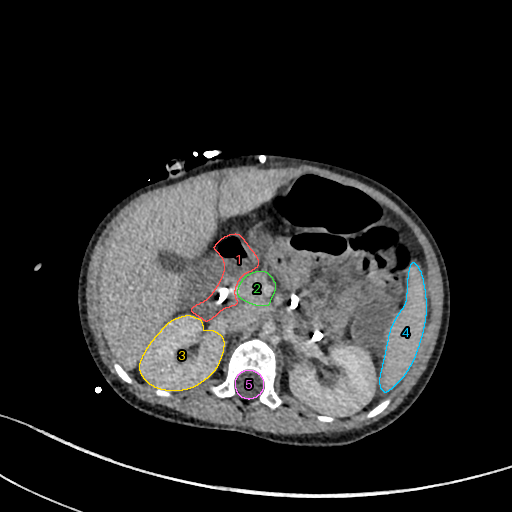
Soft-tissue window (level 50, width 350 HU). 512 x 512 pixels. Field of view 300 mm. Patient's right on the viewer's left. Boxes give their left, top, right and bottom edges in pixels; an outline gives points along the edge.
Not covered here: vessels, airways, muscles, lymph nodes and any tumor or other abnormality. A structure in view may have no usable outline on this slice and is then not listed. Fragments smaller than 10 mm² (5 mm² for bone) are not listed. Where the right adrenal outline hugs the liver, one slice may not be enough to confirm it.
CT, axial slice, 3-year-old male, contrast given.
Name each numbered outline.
1: duodenum
2: pancreas
3: right kidney
4: spleen
5: spinal canal
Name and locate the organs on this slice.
- Spinal canal: outline (244, 370) (253, 370) (260, 374) (263, 379) (263, 389) (260, 394) (256, 397) (249, 399) (244, 398) (241, 397) (236, 391) (235, 379) (237, 375)
- Liver: outline (282, 168) (294, 168) (297, 173) (280, 185) (261, 206) (221, 220) (213, 242) (197, 258) (188, 259) (169, 246) (153, 251) (151, 261) (158, 269) (181, 278) (179, 293) (172, 315) (149, 339) (135, 366) (126, 370) (109, 348) (99, 319) (100, 265) (115, 227) (139, 204) (167, 190) (244, 171)
- Gallbladder: outline (163, 248) (173, 250) (185, 259) (188, 267) (184, 273) (180, 275) (169, 273) (155, 263) (153, 258) (154, 254) (158, 250)
- Spleen: outline (412, 262) (421, 271) (425, 289) (426, 315) (423, 332) (415, 357) (408, 370) (391, 389) (384, 392) (379, 384) (380, 372) (390, 328) (406, 300) (408, 271)
- Stomach: outline (256, 228) (263, 228) (267, 230) (271, 234) (272, 238) (270, 244) (266, 248) (259, 251) (254, 249) (247, 239) (247, 234) (251, 230)
- Pancreas: outline (255, 271) (267, 272) (275, 282) (275, 290) (268, 305) (255, 305) (249, 303) (241, 299) (237, 294) (237, 289) (242, 279) (246, 275)
- Duodenum: outline (235, 233) (239, 234) (254, 252) (258, 259) (258, 265) (245, 273) (237, 282) (234, 291) (237, 303) (224, 308) (211, 319) (205, 321) (193, 313) (191, 308) (205, 300) (212, 293) (222, 276) (224, 263) (213, 247) (224, 236)
- Small intestine: outline (302, 231) (344, 236) (352, 252) (371, 256) (380, 253) (388, 261) (378, 295) (355, 311) (349, 322) (347, 338) (333, 341) (325, 347) (298, 333) (289, 313) (276, 303) (278, 282) (263, 262) (265, 252) (278, 235)
- Large intestine: outline (209, 250) (214, 252) (221, 259) (222, 270) (218, 281) (206, 297) (194, 303) (185, 310) (177, 312) (176, 309) (182, 290) (183, 278) (190, 269) (190, 263) (200, 258); outline (302, 172) (315, 172) (341, 180) (372, 195) (385, 207) (409, 246) (411, 259) (405, 271) (401, 301) (387, 328) (379, 363) (366, 347) (351, 338) (350, 327) (356, 313) (380, 296) (390, 261) (381, 252) (353, 251) (345, 235) (321, 229) (295, 228) (273, 213) (270, 201) (283, 185)
- Right kidney: outline (185, 315) (200, 319) (204, 330) (213, 330) (222, 336) (224, 346) (219, 363) (207, 378) (193, 387) (182, 390) (154, 387) (140, 373) (139, 363) (142, 355) (168, 322)
- Left kidney: outline (339, 342) (363, 348) (371, 359) (376, 375) (376, 388) (371, 400) (357, 412) (345, 417) (330, 416) (316, 411) (294, 396) (289, 388) (290, 365) (303, 359) (308, 359) (314, 365) (316, 378) (322, 385) (333, 387) (338, 381) (340, 371) (328, 348)
- Skeleton: left=116, top=366, right=129, bottom=381; left=158, top=390, right=166, bottom=395; outline (251, 340) (263, 342) (273, 353) (275, 359) (273, 390) (280, 401) (275, 407) (271, 407) (261, 401) (260, 397) (264, 390) (264, 380) (258, 371) (251, 368) (244, 369) (236, 375) (233, 380) (232, 395) (222, 397) (214, 390) (226, 380) (230, 361) (235, 350) (241, 344); left=320, top=416, right=329, bottom=421; left=370, top=402, right=387, bottom=416
- Outer skin contour: outline (251, 154) (300, 158) (343, 168) (378, 182) (416, 213) (441, 253) (449, 286) (449, 321) (437, 364) (420, 394) (400, 416) (353, 443) (335, 447) (283, 445) (236, 431) (198, 429) (152, 417) (135, 409) (106, 384) (84, 338) (78, 309) (80, 267) (90, 238) (109, 211) (132, 192) (156, 180) (169, 179) (174, 174) (181, 175) (194, 167) (223, 158)